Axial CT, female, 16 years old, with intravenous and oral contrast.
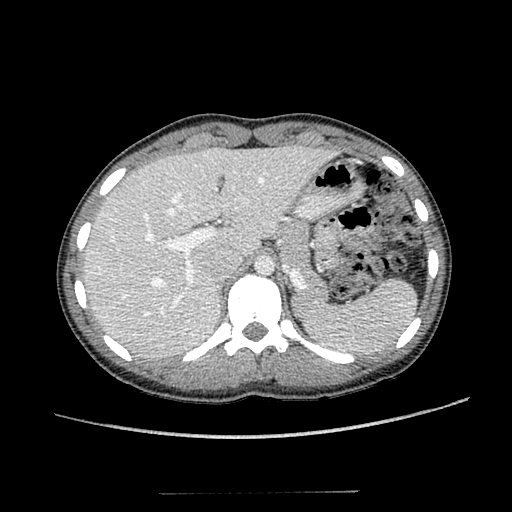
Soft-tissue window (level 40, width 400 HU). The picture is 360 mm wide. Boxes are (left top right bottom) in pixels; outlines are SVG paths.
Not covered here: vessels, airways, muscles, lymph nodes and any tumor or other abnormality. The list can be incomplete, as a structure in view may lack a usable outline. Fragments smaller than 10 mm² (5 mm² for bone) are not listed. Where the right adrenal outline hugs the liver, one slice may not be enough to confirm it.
Outlined structures:
Liver: outline M287 146L336 151L326 156L303 181L261 245L223 279L219 315L207 338L176 354L137 357L109 335L90 305L85 268L94 223L111 191L128 175L169 156L218 148Z
Spinal canal: (244 323 266 341)
Pancreas: outline M295 221H302L307 224L309 263L311 269L324 280L327 290V300L324 304L310 308L298 317L292 310L291 297L296 293L305 292L308 289V283L303 274L283 258L281 252L282 239L278 233L280 226Z
Stomach: outline M339 159L350 160L360 170L366 181L364 194L315 221L300 219L289 213L288 205L310 176L322 166Z
Spleen: outline M391 279L405 280L414 288L417 308L402 332L381 352L360 355L338 351L316 340L306 329L302 317L307 312L354 302Z
Small intestine: outline M362 199L367 201L373 218V227L370 233L352 246L331 271L319 272L315 266L313 251L316 224L324 218L337 214L342 208Z
Large intestine: outline M366 162L386 169L403 187L419 223L421 245L408 258L407 269L403 273L382 279L357 297L335 301L329 294L331 277L375 227L368 180L362 169Z
Skeleton: (74 281 86 307); (77 222 90 248); outline M121 168H123L125 171L119 181L107 193H100V188L105 180L113 172Z; outline M105 335L109 336L124 347L130 355V359H124L113 351L105 342L103 338Z; outline M247 275L264 277L276 285L281 301L278 325L283 320H289L300 338L332 351L351 355L353 359L347 363L333 362L311 350L298 337L282 333L280 335L285 338L287 344L284 351H278L274 345L266 346L258 353L241 347L229 355L224 348L231 339L229 337L198 358L185 361L184 356L205 342L222 324L226 322L232 325L228 315V295L232 286Z with a hole M252 321L262 323L269 330L259 341L249 340L241 332Z; outline M384 156L391 157L400 163L404 170L402 175L399 176L383 162L382 158Z; outline M416 318L420 320V324L416 332L401 347H397L396 345L398 338Z; outline M417 199L425 206L427 210L428 215L425 221L420 219L415 210L416 209L414 202Z; (428 250 438 277)
Outer skin contour: outline M300 112L340 120L383 140L408 160L433 196L449 239L451 274L441 317L427 346L407 369L391 379L345 395L309 401L250 397L230 403H191L144 393L112 376L90 356L73 333L62 310L56 283L60 244L86 190L104 167L126 148L182 118L197 114L267 118Z